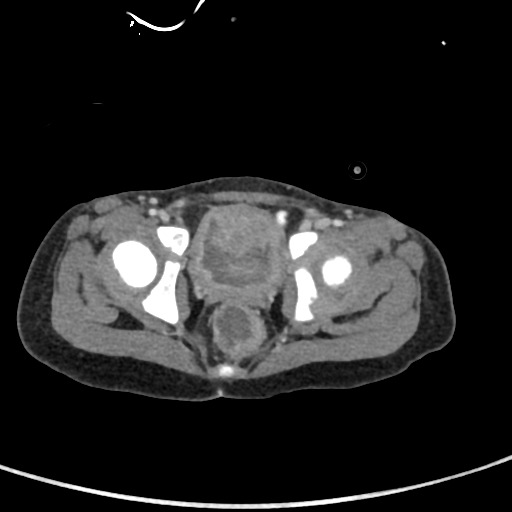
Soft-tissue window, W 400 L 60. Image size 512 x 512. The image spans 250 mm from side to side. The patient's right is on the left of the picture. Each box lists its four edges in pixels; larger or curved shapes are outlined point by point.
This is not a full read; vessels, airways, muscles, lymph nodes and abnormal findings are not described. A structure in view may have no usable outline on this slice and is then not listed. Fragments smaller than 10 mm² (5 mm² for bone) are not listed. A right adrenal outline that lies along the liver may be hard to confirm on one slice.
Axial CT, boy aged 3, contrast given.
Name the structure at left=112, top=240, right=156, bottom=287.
Right femoral head.
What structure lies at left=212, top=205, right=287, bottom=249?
Small intestine.
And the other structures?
Urinary bladder: outline (213, 211) (218, 216) (223, 230) (219, 243) (224, 248) (242, 251) (246, 246) (266, 239) (271, 240) (277, 255) (278, 277) (268, 288) (251, 293) (229, 291) (208, 284) (200, 276) (196, 267) (196, 255) (202, 231)
Rectum: left=213, top=301, right=264, bottom=361
Left femoral head: left=322, top=254, right=352, bottom=285
Other bones: outline (170, 261) (177, 263) (179, 266) (174, 285) (177, 319) (172, 323) (153, 315) (148, 312) (143, 306) (143, 301) (158, 283) (162, 277) (166, 263); left=158, top=226, right=187, bottom=254; left=222, top=367, right=230, bottom=373; left=290, top=232, right=316, bottom=257; left=295, top=268, right=316, bottom=320
Skin surface: outline (224, 176) (257, 176) (285, 182) (331, 200) (384, 212) (424, 234) (441, 253) (449, 275) (455, 325) (447, 342) (399, 373) (358, 387) (307, 389) (262, 399) (217, 398) (205, 401) (160, 399) (92, 387) (51, 369) (28, 351) (20, 338) (16, 321) (20, 291) (34, 253) (62, 214) (77, 204) (108, 194) (170, 188)